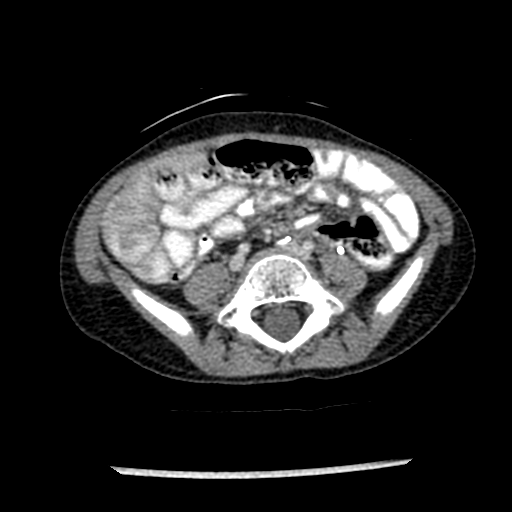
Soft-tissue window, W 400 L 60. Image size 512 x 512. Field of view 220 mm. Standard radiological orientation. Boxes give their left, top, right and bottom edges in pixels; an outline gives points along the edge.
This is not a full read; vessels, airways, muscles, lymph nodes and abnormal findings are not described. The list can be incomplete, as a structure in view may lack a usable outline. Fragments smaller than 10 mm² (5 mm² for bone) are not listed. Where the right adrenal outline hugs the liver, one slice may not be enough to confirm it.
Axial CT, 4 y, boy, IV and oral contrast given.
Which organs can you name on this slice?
Small bowel and large bowel.
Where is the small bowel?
Outline (331, 148) (346, 150) (369, 160) (392, 176) (408, 193) (420, 221) (417, 235) (409, 248) (395, 251) (374, 213) (357, 207) (289, 199) (265, 213) (242, 217) (247, 228) (245, 235) (218, 237) (208, 256) (185, 277) (173, 284) (160, 284) (147, 283) (133, 276) (98, 235) (98, 223) (107, 203) (136, 174) (149, 166) (147, 179) (150, 189) (154, 197) (165, 204) (180, 202) (193, 194) (210, 192) (229, 183) (305, 197) (315, 189) (319, 180) (316, 152); left=294, top=211, right=324, bottom=229.
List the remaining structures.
- Large bowel: outline (242, 136) (268, 138) (309, 148) (315, 157) (316, 181) (313, 186) (305, 194) (298, 195) (272, 184) (226, 179) (215, 187) (195, 190) (179, 199) (162, 199) (157, 195) (151, 178) (155, 164) (186, 150) (201, 151); outline (351, 210) (355, 210) (364, 216) (372, 216) (378, 223) (392, 253) (391, 261) (386, 266) (368, 269) (346, 244) (326, 241) (312, 234) (312, 229) (317, 223)
- Bone: outline (134, 289) (141, 291) (155, 301) (177, 312) (187, 322) (191, 330) (187, 334) (181, 335) (169, 327) (146, 309) (136, 299) (132, 292); outline (278, 255) (293, 258) (303, 264) (310, 275) (343, 306) (329, 316) (325, 327) (290, 352) (269, 347) (234, 326) (223, 326) (218, 321) (219, 313) (232, 300) (252, 267) (265, 258) with a hole (289, 299) (306, 301) (314, 310) (301, 329) (283, 343) (265, 333) (252, 321) (249, 313) (262, 303); outline (418, 257) (422, 258) (420, 270) (405, 295) (391, 311) (385, 314) (377, 311) (376, 308) (380, 300) (398, 282)
- Body surface (skin): outline (244, 109) (301, 112) (327, 120) (403, 158) (441, 186) (458, 205) (473, 237) (471, 278) (453, 310) (413, 347) (379, 366) (341, 378) (259, 385) (200, 384) (152, 372) (93, 340) (75, 324) (62, 296) (59, 264) (67, 227) (86, 193) (113, 166) (170, 126) (200, 114)